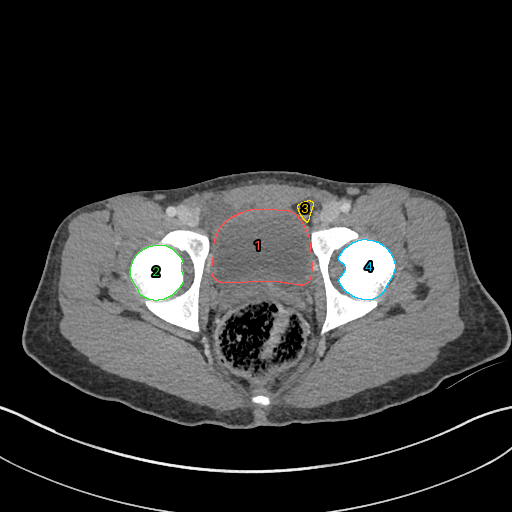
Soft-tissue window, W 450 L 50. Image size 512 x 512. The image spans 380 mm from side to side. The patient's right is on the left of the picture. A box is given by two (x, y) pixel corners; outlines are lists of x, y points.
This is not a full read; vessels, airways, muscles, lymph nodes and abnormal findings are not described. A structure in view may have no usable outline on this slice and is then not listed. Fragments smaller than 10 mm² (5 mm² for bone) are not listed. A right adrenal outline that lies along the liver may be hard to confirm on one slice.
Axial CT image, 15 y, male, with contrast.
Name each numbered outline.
1: urinary bladder
2: right femoral head
3: large intestine
4: left femoral head
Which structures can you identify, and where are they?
[{"structure": "right femoral head", "location": ["(130, 245)-(183, 300)"]},
{"structure": "urinary bladder", "location": ["outline (250, 209) (288, 210) (298, 216) (310, 242) (312, 270) (307, 283) (220, 282) (212, 276) (213, 243) (219, 227) (230, 217)"]},
{"structure": "rectum", "location": ["outline (258, 297) (285, 302) (298, 310) (307, 322) (306, 343) (297, 363) (261, 385) (228, 371) (218, 361) (213, 348) (214, 328) (220, 315) (239, 302)"]},
{"structure": "large intestine", "location": ["(297, 200)-(313, 222)"]},
{"structure": "left femoral head", "location": ["outline (361, 239) (373, 240) (385, 246) (391, 253) (395, 263) (393, 275) (384, 291) (373, 299) (361, 299) (352, 296) (342, 288) (338, 281) (345, 269) (344, 265) (338, 260) (338, 256) (349, 244)"]},
{"structure": "other bones", "location": ["outline (175, 230) (188, 230) (199, 233) (204, 235) (209, 242) (208, 254) (204, 261) (198, 292) (197, 331) (162, 319) (151, 311) (145, 303) (147, 300) (168, 302) (185, 293) (193, 283) (194, 264) (190, 255) (185, 249) (180, 249) (175, 245) (162, 241) (167, 234)", "(253, 396)-(268, 404)", "outline (333, 227) (346, 227) (358, 235) (331, 253) (327, 265) (331, 284) (342, 295) (347, 296) (353, 301) (363, 302) (374, 299) (377, 304) (362, 316) (322, 332) (326, 318) (326, 294) (319, 260) (312, 248) (311, 236) (313, 232)"]},
{"structure": "skin surface", "location": ["outline (246, 172) (297, 172) (338, 182) (396, 184) (442, 199) (461, 222) (471, 262) (480, 282) (510, 322) (510, 349) (497, 359) (449, 379) (421, 397) (368, 417) (249, 429) (227, 429) (211, 424) (180, 425) (115, 401) (93, 397) (57, 378) (28, 354) (23, 343) (26, 316) (52, 239) (71, 213) (121, 194) (183, 188)"]}]